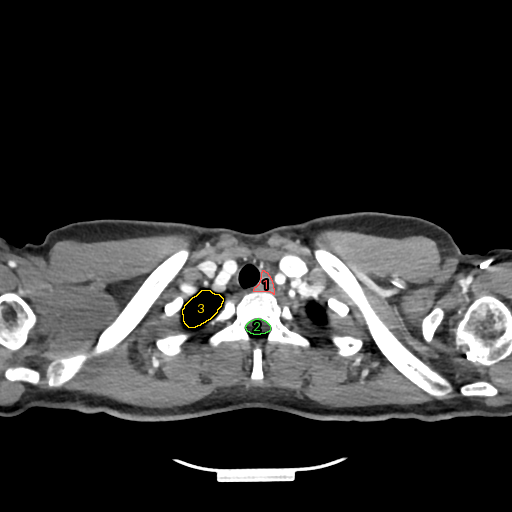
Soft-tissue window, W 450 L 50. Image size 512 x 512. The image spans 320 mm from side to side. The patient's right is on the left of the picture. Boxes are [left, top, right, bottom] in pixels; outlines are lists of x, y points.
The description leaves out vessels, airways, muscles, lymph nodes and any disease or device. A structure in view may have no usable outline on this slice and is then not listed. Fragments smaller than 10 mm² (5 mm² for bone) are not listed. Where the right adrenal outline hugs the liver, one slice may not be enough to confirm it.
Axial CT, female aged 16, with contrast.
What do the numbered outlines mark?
1: esophagus
2: spinal canal
3: right lung
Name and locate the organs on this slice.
| Structure | Location |
|---|---|
| Spinal canal | [245, 318, 270, 334] |
| Right lung | [182, 290, 223, 327] |
| Esophagus | outline 262,270 267,272 270,276 273,283 274,294 269,291 253,291 254,287 260,281 |
| Bones | [0, 294, 35, 349]; [6, 368, 38, 382]; outline 77,355 84,356 84,359 75,373 62,383 54,385 50,384 50,378 52,376 56,378 60,374 60,371 63,367 61,361 65,358; outline 182,250 187,253 182,266 137,324 114,346 98,352 96,347 101,335 116,320 152,272 168,258; [157, 335, 184, 355]; [165, 297, 182, 315]; outline 256,292 270,294 281,309 288,309 290,316 288,318 281,316 280,322 290,331 302,337 307,342 305,345 271,341 268,337 271,326 260,317 255,317 245,324 246,339 221,341 217,344 211,341 213,336 236,320 237,315 234,312 225,319 219,318 226,305 230,302 234,306 237,306 245,296; [252, 349, 262, 379]; outline 319,250 330,253 347,267 381,322 413,356 444,381 441,383 427,380 441,394 435,395 421,388 385,356 372,336 359,307 318,262 316,252; [328, 298, 347, 316]; [335, 336, 361, 355]; outline 437,308 442,312 442,317 434,330 431,338 428,340 424,336 422,330 422,323 424,319; outline 483,296 490,296 502,303 510,312 511,318 510,353 502,360 490,364 470,360 466,355 469,346 457,341 458,326 472,304; [462, 382, 496, 395] |
| Skin surface | outline 352,212 381,212 421,218 443,229 461,249 472,254 510,249 510,415 434,421 328,421 249,407 181,420 135,421 102,413 39,407 1,416 1,239 17,245 33,244 63,226 106,219 178,222 257,233 322,216 |